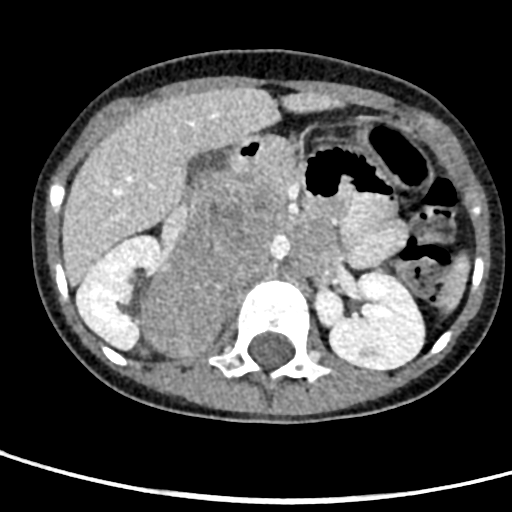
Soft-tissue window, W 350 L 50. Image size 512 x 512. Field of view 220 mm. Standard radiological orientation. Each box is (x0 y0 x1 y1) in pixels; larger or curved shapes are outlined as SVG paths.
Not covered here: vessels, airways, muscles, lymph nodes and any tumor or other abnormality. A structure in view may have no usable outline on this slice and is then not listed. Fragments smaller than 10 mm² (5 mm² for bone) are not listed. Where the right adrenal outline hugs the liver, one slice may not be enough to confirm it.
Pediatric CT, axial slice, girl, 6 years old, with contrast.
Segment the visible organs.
Liver: outline M219 88L263 90L275 101L280 118L236 141L192 154L186 161L180 197L170 212L156 223L130 233L106 249L72 287L64 258V215L74 181L91 153L114 129L141 110L176 96Z; (281 93 345 112)
Right kidney: outline M142 235L157 241L159 264L149 275L144 267H138L127 282L133 287L131 298L126 302H115L120 312L129 317L139 329L134 345L129 349H122L105 340L87 324L78 310L76 295L87 273L107 252L129 238Z
Gallbladder: (189 148 229 172)
Duodenum: outline M259 135L276 136L279 139L274 147L263 152L243 170H236L232 165V155L234 150L244 140Z
Spinal canal: (250 332 291 366)
Pancreas: (251 139 298 190)
Small intestine: outline M330 145L350 146L363 152L397 193L399 214L406 225L405 240L400 249L377 265L367 268L349 265L334 217L299 221L304 159L313 149Z
Left kidney: outline M370 272L395 278L413 299L424 324V338L418 352L406 363L390 369L362 367L339 356L330 345V330L316 309L317 294L321 290H329L341 298L342 312L346 316L363 318L361 308L365 302L357 282Z
Stomach: outline M376 119L393 124L421 148L432 170L431 178L426 185L419 188L399 186L365 146L360 137V129L366 122Z
Large intestine: outline M440 175H447L455 182L458 205L454 215L456 232L450 246L452 259L437 307L413 294L390 264V260L406 243L408 224L420 206L422 195Z
Spleen: outline M462 252H465L469 263L465 284L462 294L455 306L450 311L445 313L442 309L441 302L446 285L447 275L453 263Z
Bones: (50 185 63 206); (56 265 67 297); (103 347 125 364); outline M274 280L291 284L305 300L309 325L306 353L316 365L329 370L312 381L306 376L282 374L272 377L273 372L293 359L296 349L285 334L270 329L256 334L247 346V353L258 369L228 377L209 361L233 349L238 339L239 318L246 296L262 282Z; (432 332 450 352); (473 259 483 285)
Skin surface: outline M236 48L289 49L322 54L402 78L440 101L463 125L480 151L495 184L509 236V262L503 288L493 320L474 352L445 382L419 399L372 415L292 426L235 423L180 415L134 401L103 383L76 358L50 321L34 276L30 216L39 173L56 142L89 102L122 77L171 58Z